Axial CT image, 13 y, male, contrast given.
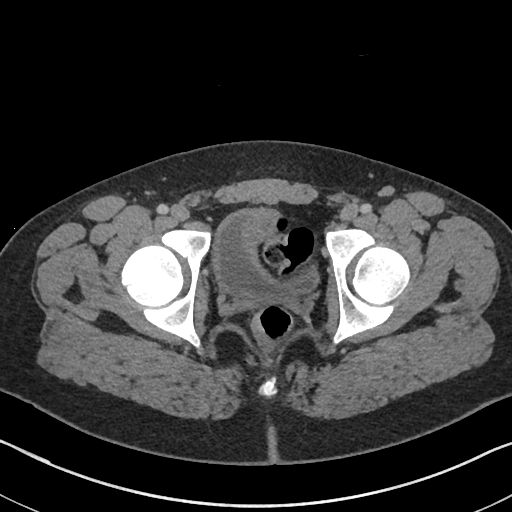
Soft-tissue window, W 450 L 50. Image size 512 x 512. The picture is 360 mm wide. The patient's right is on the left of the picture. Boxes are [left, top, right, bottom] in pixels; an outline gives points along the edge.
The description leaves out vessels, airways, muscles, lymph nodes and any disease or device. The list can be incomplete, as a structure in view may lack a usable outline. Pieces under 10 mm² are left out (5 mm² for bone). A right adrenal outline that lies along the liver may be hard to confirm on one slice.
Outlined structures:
The right femoral head is at outline 149,245 160,245 168,248 177,258 184,275 184,283 178,295 165,305 153,307 135,301 127,293 121,281 122,267 128,256 135,250; 15.3 cm². Urinary bladder at outline 245,208 273,209 281,213 275,220 276,233 262,240 256,248 257,257 267,273 276,282 280,282 315,262 320,282 314,289 298,296 264,299 233,296 219,289 211,263 214,233 226,216; 28.4 cm². The rectum is at [251, 304, 293, 355]; 8.2 cm². The large intestine is at [258, 216, 316, 280]; 11.9 cm². Left femoral head at outline 374,246 385,246 395,250 405,259 409,266 410,279 407,286 400,295 384,305 375,305 365,301 357,293 353,285 354,269 359,258 367,249; 13.2 cm². The other bones are at outline 173,230 194,230 208,232 210,235 209,246 199,263 193,296 192,321 199,341 198,345 158,327 149,321 144,314 147,307 168,306 185,297 190,289 192,274 188,259 162,241 162,237; [262, 381, 277, 395]; outline 354,229 364,231 373,238 374,242 359,250 345,267 347,288 354,297 370,306 392,306 393,309 380,324 336,342 334,337 340,322 340,304 338,285 332,257 327,248 326,235 328,232. Skin surface: outline 248,140 304,142 385,162 471,198 510,225 511,397 440,431 367,455 308,465 230,467 165,459 111,445 1,393 1,246 39,212 101,180 172,154.